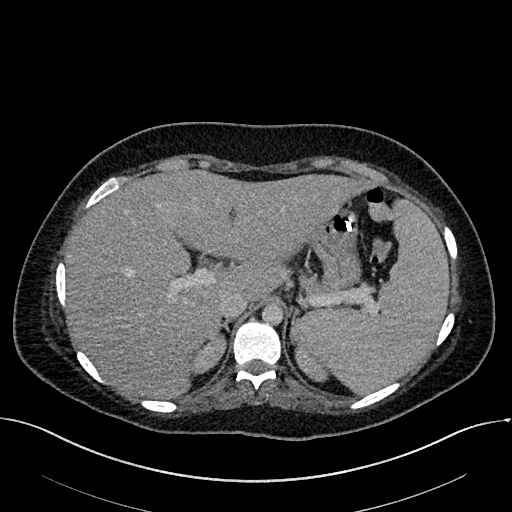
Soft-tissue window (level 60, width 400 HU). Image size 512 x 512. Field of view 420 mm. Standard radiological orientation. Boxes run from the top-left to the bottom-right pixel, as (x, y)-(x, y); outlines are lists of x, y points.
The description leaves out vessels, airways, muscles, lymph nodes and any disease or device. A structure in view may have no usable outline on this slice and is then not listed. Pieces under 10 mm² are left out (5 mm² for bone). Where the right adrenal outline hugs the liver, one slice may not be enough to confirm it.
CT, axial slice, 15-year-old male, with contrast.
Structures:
- Spinal canal: (247, 359)-(266, 374)
- Liver: outline (188, 170) (210, 172) (245, 183) (266, 183) (301, 175) (328, 175) (370, 181) (376, 185) (354, 195) (330, 213) (297, 252) (286, 260) (287, 271) (268, 294) (254, 301) (238, 293) (224, 295) (220, 299) (221, 319) (192, 354) (188, 365) (189, 385) (182, 394) (174, 398) (129, 395) (110, 385) (71, 338) (66, 311) (66, 250) (80, 220) (108, 197) (136, 180) with a hole (173, 228) (179, 230) (185, 242) (196, 249) (235, 258) (241, 263) (221, 270) (209, 286) (187, 286) (182, 279) (189, 268) (189, 259) (186, 251) (175, 243) (170, 232)
- Gallbladder: outline (173, 230) (175, 230) (181, 236) (183, 242) (186, 245) (193, 248) (195, 251) (192, 251) (179, 245) (172, 233)
- Spleen: outline (397, 199) (415, 204) (430, 219) (441, 238) (449, 272) (445, 314) (432, 347) (412, 369) (389, 385) (371, 393) (357, 394) (310, 349) (298, 342) (294, 333) (299, 319) (315, 310) (348, 309) (367, 316) (380, 315) (378, 297) (390, 280) (390, 270) (398, 254) (393, 212) (393, 203)
- Stomach: outline (339, 207) (352, 210) (357, 217) (356, 243) (362, 264) (361, 280) (357, 284) (343, 289) (322, 282) (323, 264) (309, 244) (314, 233)
- Pancreas: outline (302, 275) (306, 276) (311, 282) (317, 282) (328, 286) (332, 286) (337, 289) (335, 292) (330, 294) (311, 295) (307, 293) (300, 284) (299, 280)
- Large intestine: (364, 187)-(393, 222); (369, 235)-(391, 264)
- Right adrenal gland: outline (229, 317) (236, 317) (234, 321) (227, 324) (229, 332) (227, 332) (226, 329) (222, 327) (216, 336) (212, 339) (211, 335) (214, 330)
- Left adrenal gland: (291, 307)-(299, 326)
- Right kidney: outline (221, 333) (224, 334) (226, 337) (226, 348) (221, 359) (216, 365) (209, 370) (201, 374) (196, 374) (192, 369) (192, 363) (194, 359) (208, 343) (212, 342)
- Left kidney: outline (297, 344) (301, 344) (304, 346) (325, 368) (328, 373) (328, 378) (326, 381) (314, 381) (303, 372) (296, 360) (294, 352)
- Bones: (56, 264)-(65, 303); outline (79, 352) (81, 352) (89, 360) (95, 368) (101, 381) (94, 378) (83, 367) (77, 357); outline (112, 178) (117, 183) (117, 188) (96, 202) (89, 206) (86, 206) (92, 195) (103, 184); (142, 401)-(175, 412); (234, 322)-(279, 364); outline (240, 370) (253, 376) (258, 376) (265, 372) (273, 370) (275, 373) (275, 377) (264, 379) (256, 388) (250, 379) (236, 379) (238, 372); outline (395, 383) (398, 384) (397, 387) (391, 393) (381, 399) (361, 407) (352, 407) (353, 404) (366, 396); outline (450, 314) (453, 316) (453, 324) (451, 329) (444, 339) (440, 343) (438, 343) (437, 341) (441, 327) (445, 319); outline (446, 228) (451, 232) (455, 241) (455, 257) (453, 257) (450, 254) (445, 240) (444, 233)
- Skin surface: outline (174, 122) (341, 124) (382, 134) (418, 154) (445, 181) (465, 209) (487, 261) (495, 302) (495, 329) (489, 350) (475, 372) (448, 391) (386, 423) (344, 435) (304, 441) (237, 433) (157, 433) (95, 411) (37, 377) (18, 354) (12, 333) (12, 317) (22, 267) (38, 230) (68, 183) (97, 154) (141, 130)